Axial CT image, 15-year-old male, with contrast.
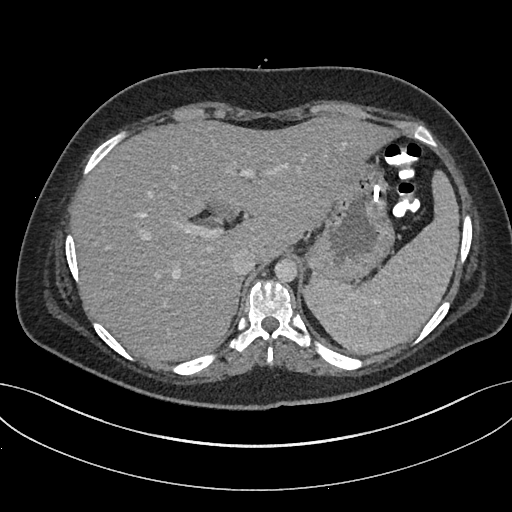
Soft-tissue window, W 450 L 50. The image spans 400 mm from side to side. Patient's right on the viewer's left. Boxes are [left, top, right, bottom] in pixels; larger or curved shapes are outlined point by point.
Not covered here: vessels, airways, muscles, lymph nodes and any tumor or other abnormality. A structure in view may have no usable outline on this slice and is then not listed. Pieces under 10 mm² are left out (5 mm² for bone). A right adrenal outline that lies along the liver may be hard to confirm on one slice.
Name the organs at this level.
Liver, spinal canal, spleen, stomach and large intestine.
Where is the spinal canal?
Outline 270,316 277,320 278,325 274,330 267,331 262,327 262,321.
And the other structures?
- Liver: outline 321,117 363,120 401,133 356,166 334,196 319,225 293,244 268,255 247,273 241,283 235,315 215,344 182,360 149,359 129,351 98,322 82,281 74,237 74,216 86,180 112,150 149,128 193,120 211,119 249,130 269,131; 288.8 cm²
- Spleen: outline 436,170 448,180 458,208 457,250 443,295 424,324 408,338 368,353 351,351 339,343 312,312 304,298 305,290 318,274 352,285 371,280 433,219 433,175; 73.4 cm²
- Stomach: outline 366,161 378,166 383,174 385,211 395,236 388,253 374,268 359,279 348,282 316,270 305,256 321,234 336,197; 40.5 cm²
- Large intestine: outline 409,140 417,142 422,148 421,158 413,164 414,180 416,184 414,194 420,205 416,211 406,209 404,215 398,217 392,212 399,199 396,190 400,181 398,168 389,164 385,160 383,151 390,143 402,144; 10.9 cm²
- Bones: outline 68,236 72,238 74,243 78,272 77,280 72,274 66,257 66,240; outline 118,135 121,136 109,151 90,170 85,172 86,166 93,153 102,144; outline 94,324 99,324 123,348 131,359 125,357 107,344 95,330; outline 206,355 210,355 213,358 208,365 199,371 186,375 174,371 174,368 180,364; outline 262,281 278,283 287,290 289,294 288,303 291,308 288,325 297,333 297,337 303,337 307,334 310,339 308,345 300,345 281,334 274,338 272,337 273,332 279,327 280,323 274,316 268,315 260,323 261,327 269,335 267,339 259,335 241,351 230,345 240,335 244,337 244,333 249,329 251,325 248,315 250,310 250,292 258,282; [239, 318, 244, 329]; [267, 347, 272, 361]; [294, 315, 305, 331]; outline 317,344 320,344 343,356 358,360 361,363 358,367 354,369 344,369 335,366 322,357 317,350; outline 419,127 421,127 429,133 435,145 423,141 415,136 416,131; outline 444,303 447,303 449,305 445,315 425,336 420,340 416,341 426,324 440,306; outline 466,217 469,218 471,223 471,240 467,254 465,258 462,260 461,244 464,220
- Skin surface: outline 262,66 345,66 381,72 423,90 453,116 485,163 510,216 510,319 490,337 376,391 330,403 282,405 258,411 195,407 150,397 85,371 37,345 18,318 18,260 38,197 78,129 107,100 146,78 194,68